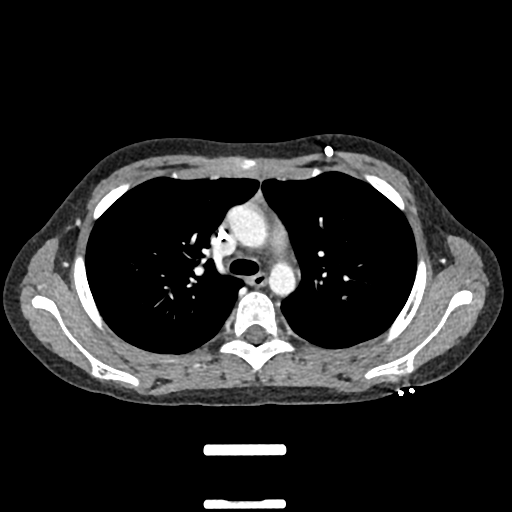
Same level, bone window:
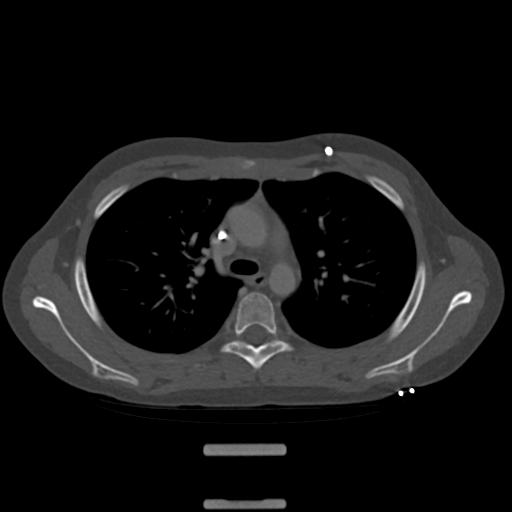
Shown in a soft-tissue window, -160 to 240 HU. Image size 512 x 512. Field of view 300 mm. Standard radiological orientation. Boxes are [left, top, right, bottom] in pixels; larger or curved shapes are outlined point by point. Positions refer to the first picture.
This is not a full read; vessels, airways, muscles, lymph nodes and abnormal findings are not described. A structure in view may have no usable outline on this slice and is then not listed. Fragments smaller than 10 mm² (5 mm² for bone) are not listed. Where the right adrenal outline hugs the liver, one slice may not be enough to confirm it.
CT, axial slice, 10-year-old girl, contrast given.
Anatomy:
[{"structure": "right lung", "location": ["outline 160,177 177,180 248,178 258,182 256,191 248,199 227,210 210,235 209,246 201,249 202,256 193,268 193,274 199,277 204,273 206,262 211,260 220,274 237,277 243,284 217,333 184,353 148,351 121,338 101,315 86,275 86,246 96,221 129,190"], "area": "72.3 cm²"},
{"structure": "spinal canal", "location": ["outline 254,325 261,326 265,330 266,338 261,343 254,344 249,342 245,338 245,333 247,329"]},
{"structure": "esophagus", "location": ["[245, 273, 267, 287]"]},
{"structure": "left lung", "location": ["outline 327,172 340,172 360,180 384,196 407,221 415,244 413,282 395,318 374,337 346,347 323,347 309,341 290,326 282,312 282,303 302,281 302,270 286,225 266,199 268,180 309,180 with a hole 320,215 324,217 323,230 317,224 with a hole 344,273 357,281 345,282 341,278 with a hole 315,277 324,280 317,291 313,286"], "area": "63.5 cm²"},
{"structure": "bones", "location": ["outline 37,295 46,297 55,304 66,329 90,355 114,369 128,373 133,376 138,381 137,385 117,379 99,377 94,375 92,373 91,362 66,335 56,317 46,309 35,308 32,305 31,301", "outline 78,258 80,258 83,262 87,285 100,319 100,326 98,326 93,321 84,309 75,287 74,267 76,260", "outline 122,185 127,185 125,191 100,215 94,217 94,210 99,202 113,189", "outline 274,339 278,339 287,343 290,345 292,349 289,351 283,351 274,354 265,361 258,369 254,369 247,361 237,354 221,351 222,347 225,344 234,340 239,340 247,344 250,344 254,347 257,347 266,342 270,342", "outline 253,292 263,294 271,302 276,326 275,335 267,331 263,326 258,323 253,323 239,335 236,334 235,324 239,304 244,296", "[243, 160, 254, 167]", "outline 462,290 467,290 471,292 471,301 468,304 461,304 456,306 449,313 437,333 414,355 412,362 413,368 411,371 381,374 370,378 367,378 365,376 373,368 403,357 417,347 437,327 454,294", "outline 367,176 375,176 392,187 401,198 403,202 403,208 399,207 378,190 367,179", "outline 421,262 423,262 425,266 426,279 420,302 409,323 400,333 389,340 388,338 390,330 410,296 416,279 418,267"]},
{"structure": "skin surface", "location": ["outline 316,134 360,136 396,152 415,169 443,205 493,253 503,282 501,307 481,342 448,375 427,384 403,386 385,397 357,403 156,407 88,391 61,379 41,363 14,332 1,310 1,283 22,247 50,219 76,185 109,154 154,138 278,143"]}]